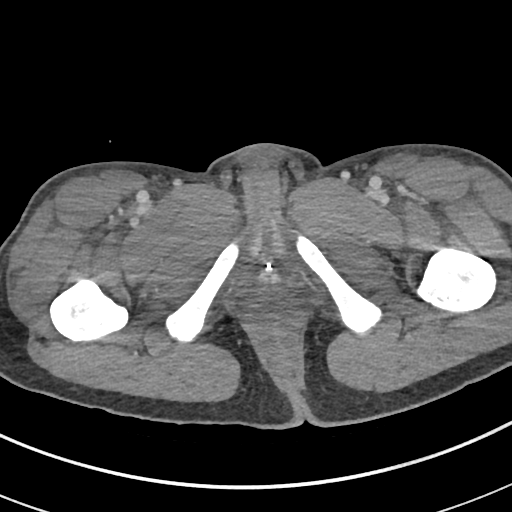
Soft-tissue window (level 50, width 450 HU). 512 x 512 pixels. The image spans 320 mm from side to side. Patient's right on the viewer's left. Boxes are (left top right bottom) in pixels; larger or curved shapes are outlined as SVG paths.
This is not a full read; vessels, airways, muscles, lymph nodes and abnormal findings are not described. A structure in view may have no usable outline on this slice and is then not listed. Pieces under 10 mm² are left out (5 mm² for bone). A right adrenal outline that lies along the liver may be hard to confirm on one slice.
CT, axial slice, boy, 16 years old, contrast given.
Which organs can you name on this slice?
Right proximal femur and left proximal femur.
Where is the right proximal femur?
Outline M81 281L93 282L104 296L126 310L127 320L123 327L84 340L72 339L59 331L52 321L50 308L56 298Z; 12.4 cm².
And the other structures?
Left proximal femur: outline M445 250H456L472 255L492 268L494 287L491 295L482 305L470 309H448L430 303L418 293L432 256Z; 14.0 cm²
Other bones: outline M230 244L237 247V256L207 308L201 329L189 341H182L172 336L166 325V320L193 295L220 254Z; (266 262 271 270); outline M299 236L309 240L321 252L336 273L356 293L379 309L381 314L379 319L368 329L361 333L356 332L345 324L340 310L325 282L298 251L297 243Z
Skin surface: outline M258 143L299 148L324 162L384 146L443 144L481 154L509 172L510 369L422 407L383 419L342 427L301 425L288 429L172 424L137 419L33 393L1 379L0 244L16 225L33 194L47 180L75 166L117 160L196 171L225 154Z